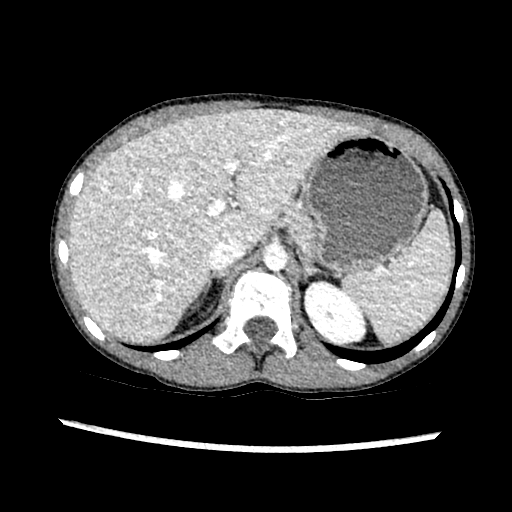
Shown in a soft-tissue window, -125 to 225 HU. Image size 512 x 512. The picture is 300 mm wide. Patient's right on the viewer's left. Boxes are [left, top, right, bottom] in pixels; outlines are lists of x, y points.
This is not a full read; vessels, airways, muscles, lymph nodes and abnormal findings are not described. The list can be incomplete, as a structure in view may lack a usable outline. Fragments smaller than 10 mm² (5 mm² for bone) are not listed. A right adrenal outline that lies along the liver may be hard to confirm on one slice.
CT, axial slice, 10-year-old boy, contrast-enhanced.
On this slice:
Spinal canal: [243, 316, 277, 341]
Right lung: outline 196,334 197,335 194,338 180,347 176,347 173,349 155,348 162,347 173,342 177,342 179,340 183,340
Left lung: outline 446,301 446,309 441,320 418,343 416,343 402,355 392,359 388,359 386,361 379,361 376,363 365,363 363,361 355,361 353,359 343,357 334,352 332,349 333,347 335,347 342,348 345,350 355,350 357,352 377,352 380,350 387,350 389,348 399,346 421,332 433,320
Liver: outline 254,109 286,110 339,120 365,128 367,132 342,137 324,148 313,160 283,211 252,247 248,249 238,239 228,238 213,248 209,273 202,288 165,335 154,340 135,341 107,330 94,319 80,299 70,263 72,219 89,178 112,152 152,130 193,118
Spleen: outline 434,208 442,214 449,235 450,265 445,289 433,311 420,325 400,339 383,343 364,312 343,289 342,278 355,271 387,270 389,264 414,240
Stomach: outline 357,135 385,139 406,153 425,180 428,201 416,231 391,256 370,267 338,270 324,265 316,256 319,228 306,201 306,187 320,155 334,143
Pancreas: [286, 207, 317, 258]
Right adrenal gland: outline 216,296 217,299 209,312 205,316 200,316 208,309; [206, 269, 229, 291]
Left adrenal gland: [302, 262, 329, 282]
Left kidney: outline 315,281 324,281 336,286 355,303 362,314 365,326 364,335 360,340 349,343 337,342 327,338 317,330 310,320 304,305 306,290
Bones: [58, 240, 68, 263]; [70, 173, 83, 195]; [84, 317, 104, 340]; [154, 350, 179, 360]; outline 249,271 272,275 289,287 289,320 296,347 295,353 290,357 286,357 286,351 281,346 271,341 278,331 277,323 269,316 262,314 254,315 243,323 242,330 249,340 241,343 233,351 226,353 213,343 213,340 227,328 227,319 231,309 229,301 233,297 236,285; [337, 359, 364, 370]; [415, 332, 435, 350]; [454, 200, 463, 222]; [456, 265, 465, 287]
Skin surface: outline 226,92 326,100 380,112 421,131 445,156 461,185 471,214 473,270 469,290 453,325 440,344 420,362 381,385 360,391 297,393 258,384 226,391 188,391 165,385 117,364 98,351 77,329 60,299 50,265 54,207 69,171 96,140 128,116 166,100